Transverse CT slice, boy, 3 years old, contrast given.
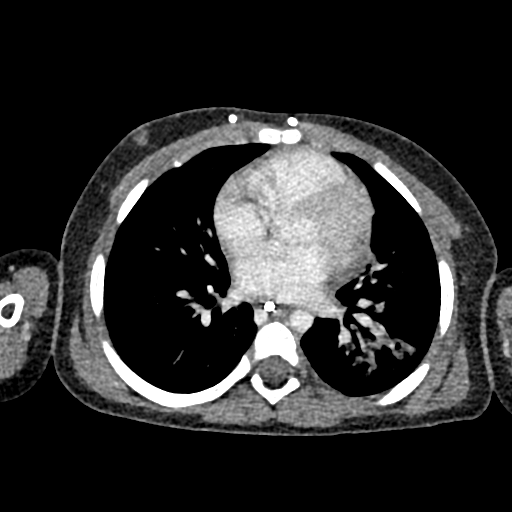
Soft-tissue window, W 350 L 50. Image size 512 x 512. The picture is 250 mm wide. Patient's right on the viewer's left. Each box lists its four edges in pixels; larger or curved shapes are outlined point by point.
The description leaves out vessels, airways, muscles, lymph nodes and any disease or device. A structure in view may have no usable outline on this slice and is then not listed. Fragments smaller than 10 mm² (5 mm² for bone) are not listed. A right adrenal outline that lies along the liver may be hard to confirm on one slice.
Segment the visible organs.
[{"structure": "right lung", "location": ["outline (246, 144) (262, 144) (266, 148) (228, 175) (215, 194) (211, 226) (201, 229) (219, 245) (229, 283) (224, 293) (207, 283) (203, 301) (185, 288) (174, 293) (185, 300) (180, 307) (190, 308) (193, 311) (191, 317) (197, 316) (204, 328) (212, 323) (214, 309) (223, 316) (233, 308) (238, 311) (240, 306) (248, 304) (255, 333) (238, 361) (216, 383) (197, 391) (169, 391) (139, 375) (121, 357) (110, 336) (104, 311) (104, 280) (110, 254) (122, 223) (161, 176) (180, 168) (205, 150) with a hole (200, 243) (218, 262) (218, 270) (202, 259)"]},
{"structure": "heart", "location": ["outline (287, 147) (315, 148) (341, 162) (362, 184) (370, 203) (370, 238) (359, 267) (334, 290) (299, 299) (262, 295) (242, 285) (224, 255) (214, 215) (218, 195) (232, 175) (263, 155)"]},
{"structure": "esophagus", "location": ["left=255, top=298, right=289, bottom=318"]},
{"structure": "vertebral canal", "location": ["left=262, top=357, right=287, bottom=383"]},
{"structure": "left lung", "location": ["outline (340, 154) (351, 154) (364, 161) (417, 214) (427, 231) (439, 278) (439, 314) (426, 352) (397, 383) (367, 395) (347, 395) (322, 379) (301, 345) (302, 337) (315, 320) (328, 319) (338, 325) (337, 346) (352, 358) (354, 366) (365, 364) (368, 373) (377, 367) (378, 350) (384, 348) (400, 361) (415, 350) (405, 340) (391, 335) (374, 316) (373, 313) (383, 311) (384, 301) (360, 297) (351, 309) (336, 295) (349, 284) (354, 290) (366, 282) (374, 284) (376, 274) (387, 266) (377, 260) (371, 248) (376, 212) (368, 188) (338, 158)"]},
{"structure": "bone", "location": ["left=1, top=294, right=23, bottom=327", "left=90, top=257, right=103, bottom=313", "outline (105, 344) (107, 344) (121, 361) (141, 379) (161, 390) (174, 394) (192, 394) (215, 386) (226, 378) (243, 358) (247, 359) (249, 368) (242, 377) (213, 399) (192, 405) (171, 407) (149, 399) (130, 386) (119, 375) (108, 359) (104, 350)", "left=118, top=181, right=146, bottom=220", "left=174, top=161, right=179, bottom=165", "outline (255, 375) (257, 375) (260, 378) (263, 386) (269, 390) (277, 390) (282, 388) (290, 379) (295, 379) (298, 385) (273, 403) (262, 395) (253, 385) (252, 378)", "left=255, top=322, right=297, bottom=364", "left=259, top=128, right=299, bottom=143", "outline (377, 164) (382, 164) (406, 187) (417, 202) (418, 209) (414, 208) (402, 194) (377, 170)", "outline (423, 365) (427, 367) (425, 375) (410, 392) (400, 399) (391, 403) (382, 402) (382, 399) (399, 383)", "left=440, top=262, right=453, bottom=331"]},
{"structure": "body surface (skin)", "location": ["outline (214, 106) (272, 113) (336, 114) (370, 122) (408, 138) (453, 175) (483, 217) (497, 254) (511, 269) (510, 409) (494, 396) (483, 412) (470, 419) (371, 433) (290, 437) (283, 434) (192, 431) (126, 419) (93, 409) (61, 383) (50, 362) (41, 378) (24, 393) (1, 401) (1, 254) (25, 248) (44, 248) (57, 257) (64, 229) (84, 187) (108, 153) (129, 132) (163, 116)"]}]